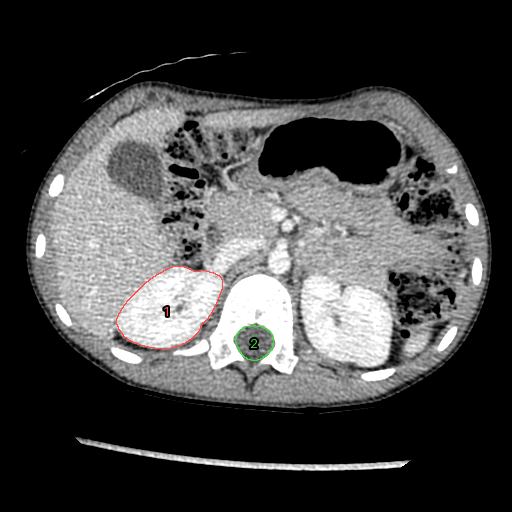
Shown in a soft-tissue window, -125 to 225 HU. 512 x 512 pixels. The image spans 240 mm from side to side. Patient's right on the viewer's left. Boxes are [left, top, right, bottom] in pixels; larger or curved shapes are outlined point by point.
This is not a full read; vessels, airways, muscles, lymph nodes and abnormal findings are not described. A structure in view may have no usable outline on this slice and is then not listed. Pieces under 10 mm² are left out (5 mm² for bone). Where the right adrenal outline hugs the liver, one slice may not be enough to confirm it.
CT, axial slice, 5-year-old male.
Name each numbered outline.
1: right kidney
2: spinal canal
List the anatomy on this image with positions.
| Organ or tissue | Where |
|---|---|
| Liver | outline 162,107 181,110 183,119 176,130 156,141 121,139 107,154 104,169 115,186 153,208 155,225 171,242 174,261 147,277 123,301 110,338 85,328 62,299 53,257 54,212 74,168 104,133 136,113; [204, 108, 303, 130] |
| Gallbladder | outline 129,140 148,144 157,155 162,185 160,194 156,198 141,197 130,193 116,184 107,172 107,162 114,148 120,143 |
| Right kidney | outline 172,266 184,266 194,271 206,270 221,277 222,289 211,314 191,339 175,347 154,348 128,340 116,324 118,313 146,281 |
| Large intestine | outline 191,115 200,116 203,125 210,130 252,129 258,133 254,153 226,173 213,192 205,221 203,258 195,266 183,265 176,260 168,233 158,226 155,208 164,190 159,145 168,141; outline 405,131 414,134 427,147 447,178 465,221 467,235 460,289 452,311 444,319 425,324 409,337 401,338 394,328 392,301 386,292 386,283 395,272 425,270 432,259 428,234 398,215 383,193 404,163 401,134 |
| Duodenum | outline 227,182 232,185 233,191 231,194 229,211 225,223 226,237 224,243 215,257 209,258 205,254 205,242 210,219 212,199 220,188 |
| Pancreas | [227, 190, 279, 236]; outline 327,238 350,239 374,253 385,267 383,289 378,290 360,283 334,281 314,270 308,260 310,247 314,242 |
| Stomach | outline 306,115 386,122 399,135 403,145 403,160 398,172 389,183 378,188 352,187 321,171 293,181 274,181 262,186 241,185 235,180 235,169 257,156 263,138 272,128 |
| Spinal canal | [235, 325, 273, 360] |
| Small intestine | outline 318,173 344,186 385,198 397,218 427,236 427,267 390,267 338,223 311,220 293,210 284,199 285,190 |
| Left kidney | outline 313,275 338,284 369,288 387,302 391,313 391,337 384,361 372,367 356,367 332,361 314,347 304,330 300,309 303,286 |
| Spleen | outline 424,328 427,329 428,334 427,340 422,349 413,355 405,357 402,356 404,347 410,338 419,330 |
| Bones | [35, 234, 45, 257]; [49, 175, 63, 196]; [56, 304, 71, 325]; [111, 347, 140, 363]; [174, 339, 208, 355]; outline 254,276 264,276 275,281 290,299 292,353 297,358 290,373 261,362 273,349 275,340 271,331 257,322 242,326 233,337 242,360 234,360 219,368 211,365 208,354 212,346 210,336 218,326 224,303 231,289 240,280; [362, 368, 394, 380]; [437, 327, 456, 350]; [448, 166, 456, 173]; [465, 204, 478, 225]; [472, 258, 482, 284] |
| Skin surface | outline 143,80 288,99 319,98 367,86 387,86 416,100 463,157 489,223 491,266 485,298 471,330 456,352 424,379 381,401 341,409 271,411 202,405 143,391 114,379 74,350 47,318 30,282 26,261 30,210 44,175 72,134 109,96 |